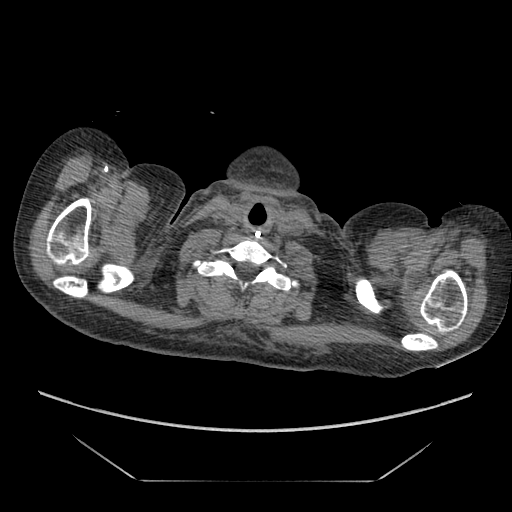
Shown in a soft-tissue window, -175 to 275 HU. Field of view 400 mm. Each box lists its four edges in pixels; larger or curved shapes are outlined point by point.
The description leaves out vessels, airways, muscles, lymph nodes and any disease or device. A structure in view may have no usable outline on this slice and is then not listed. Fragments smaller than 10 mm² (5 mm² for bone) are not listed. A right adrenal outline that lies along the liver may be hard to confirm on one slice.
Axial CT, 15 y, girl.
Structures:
[{"structure": "spinal canal", "location": ["left=235, top=261, right=257, bottom=280"]},
{"structure": "esophagus", "location": ["left=245, top=228, right=266, bottom=240"]},
{"structure": "skeleton", "location": ["left=48, top=198, right=91, bottom=264", "left=54, top=276, right=87, bottom=296", "left=99, top=264, right=132, bottom=292", "left=195, top=260, right=235, bottom=278", "left=229, top=240, right=269, bottom=263", "outline (266, 268) (272, 268) (278, 274) (286, 277) (290, 283) (289, 288) (285, 289) (282, 286) (275, 287) (266, 281) (255, 281) (258, 274)", "outline (361, 280) (366, 280) (370, 284) (373, 291) (373, 295) (380, 307) (380, 309) (377, 312) (370, 310) (358, 300) (356, 295) (356, 286) (358, 282)", "left=402, top=334, right=436, bottom=349", "left=420, top=270, right=467, bottom=329"]},
{"structure": "outer skin contour", "location": ["outline (83, 127) (95, 128) (108, 135) (133, 164) (154, 164) (171, 170) (189, 192) (220, 179) (245, 151) (257, 146) (273, 148) (291, 163) (303, 193) (339, 222) (369, 206) (389, 202) (412, 206) (433, 223) (465, 204) (491, 208) (510, 228) (510, 291) (501, 321) (489, 339) (476, 350) (443, 365) (396, 377) (321, 369) (298, 371) (240, 361) (168, 355) (86, 335) (56, 318) (31, 295) (18, 274) (14, 258) (18, 211) (36, 163) (58, 137)"]}]